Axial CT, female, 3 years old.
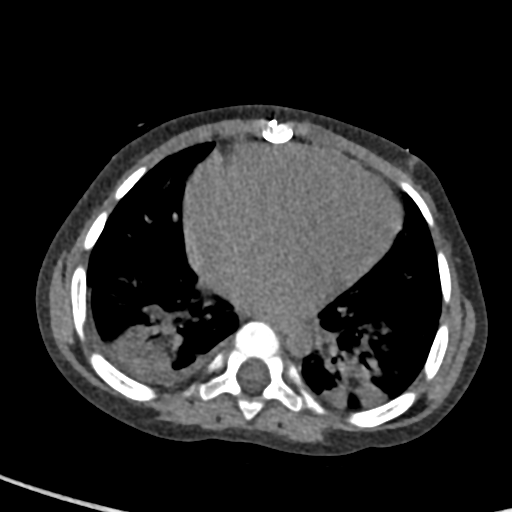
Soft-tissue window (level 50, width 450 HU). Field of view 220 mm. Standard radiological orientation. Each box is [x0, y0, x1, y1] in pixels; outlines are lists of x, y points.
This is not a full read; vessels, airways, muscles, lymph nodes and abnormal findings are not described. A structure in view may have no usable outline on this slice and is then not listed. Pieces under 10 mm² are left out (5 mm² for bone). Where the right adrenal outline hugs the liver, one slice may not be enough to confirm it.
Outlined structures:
[{"structure": "spinal canal", "location": ["[239, 360, 268, 392]"]},
{"structure": "right lung", "location": ["outline 207,142 213,146 183,180 179,207 171,212 171,221 181,228 185,262 195,277 193,294 187,302 178,297 165,305 156,301 144,303 137,310 144,319 132,323 127,321 110,337 100,330 92,307 94,288 88,283 92,251 118,203 143,177 165,158 with a hole 120,262 130,271 125,275 130,278 133,274 141,279 145,289 134,288 106,274"], "area": "22.0 cm²"},
{"structure": "left lung", "location": ["[302, 364, 333, 391]", "outline 407,197 421,213 431,237 441,302 435,334 423,364 408,385 392,396 385,389 383,380 388,375 397,376 400,371 389,362 388,371 385,370 377,355 392,354 394,350 389,340 409,331 395,331 383,318 366,321 352,327 356,341 346,347 339,340 348,328 337,326 328,329 322,324 320,314 335,304 341,320 356,315 354,309 338,301 353,296 367,285 381,269 381,262 398,237 408,236 405,228"], "area": "18.6 cm²"},
{"structure": "heart", "location": ["outline 236,142 312,144 334,150 377,177 401,207 399,227 382,255 312,315 285,319 252,317 208,288 190,263 183,217 188,184 209,155"], "area": "54.9 cm²"},
{"structure": "esophagus", "location": ["[276, 319, 298, 333]"]},
{"structure": "left nipple region", "location": ["[408, 155, 418, 172]"]},
{"structure": "bones", "location": ["[71, 268, 85, 335]", "[84, 213, 106, 248]", "outline 95,354 101,356 109,364 125,376 148,388 153,394 153,396 146,400 133,399 112,387 99,375 94,368 91,359 92,356", "outline 140,168 145,169 143,173 122,196 117,198 116,192 118,188 125,180", "outline 251,322 263,323 273,332 277,341 277,348 273,355 281,361 281,379 301,399 299,409 294,410 277,398 264,397 263,392 271,382 270,371 265,361 254,355 247,357 237,369 235,379 240,388 238,393 221,392 207,399 201,396 200,387 226,371 228,359 237,349 237,334", "[239, 401, 261, 418]", "[262, 119, 292, 143]", "[303, 392, 322, 412]", "outline 407,393 412,393 414,395 411,404 400,414 390,419 370,427 359,426 350,420 354,414 382,406", "outline 402,183 408,184 423,200 431,216 431,224 428,222 413,198 402,187", "outline 442,326 445,326 447,328 447,345 437,371 431,378 429,378 426,373 425,365 436,335", "[438, 253, 450, 301]"]},
{"structure": "skin surface", "location": ["outline 248,104 306,110 377,134 419,158 441,184 473,257 485,305 487,333 481,360 467,388 448,413 418,437 398,445 331,457 306,456 230,441 165,439 136,429 99,409 69,383 52,360 37,319 38,276 52,240 90,184 123,147 145,130 187,114"]}]